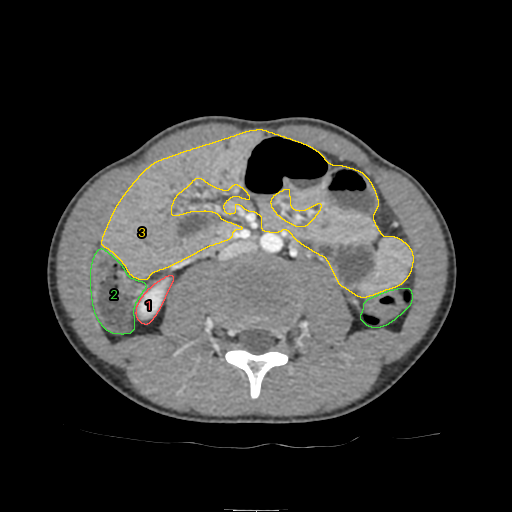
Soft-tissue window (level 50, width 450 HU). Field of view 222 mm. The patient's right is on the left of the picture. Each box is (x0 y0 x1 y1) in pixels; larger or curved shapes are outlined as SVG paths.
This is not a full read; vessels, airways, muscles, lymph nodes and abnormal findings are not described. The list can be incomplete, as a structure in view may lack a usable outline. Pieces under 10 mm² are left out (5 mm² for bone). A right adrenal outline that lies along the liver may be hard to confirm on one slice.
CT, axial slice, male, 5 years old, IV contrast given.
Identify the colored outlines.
1: right kidney
2: large bowel
3: small bowel
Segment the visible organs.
The small bowel is at outline M256 129L306 144L329 163L353 168L369 179L378 199L373 215L375 224L384 236L401 239L412 251L411 271L401 284L366 297L355 295L338 283L323 256L301 244L287 230H262L261 217L238 204L234 213H226L223 205L230 197L249 198L241 187L235 184L228 190H222L200 178L193 180L176 196L171 213L215 212L222 219L242 227L236 229L229 239L155 271L147 279L129 274L122 262L101 244L116 205L151 164Z with a hole M284 189L289 190L290 205L295 210H305L318 203L321 205L306 225L296 226L286 221L271 206L273 196Z; area 49.8 cm². Large bowel at outline M100 248L111 254L131 278L142 281L146 285L135 303L133 309L134 329L130 333H112L106 330L94 313L90 291V268L94 254Z; (360 288 412 327); area 8.8 cm². Right kidney at outline M168 275L173 276V281L159 310L149 323H141L137 319L135 313L136 306L140 298L147 289L154 283Z; area 1.9 cm². Bone at outline M232 350H244L254 355H261L270 351H277L285 354L287 356V361L283 365L271 367L264 374L261 381L259 394L257 397L253 398L250 394V382L245 371L229 363L225 358L226 353Z. The body surface (skin) is at outline M205 116L258 121L311 118L336 125L413 177L439 209L448 228L455 257V286L449 310L436 336L413 365L392 386L365 405L336 417L299 423H208L179 419L148 409L120 393L83 360L64 334L52 306L47 268L52 238L69 202L96 173L161 131Z.